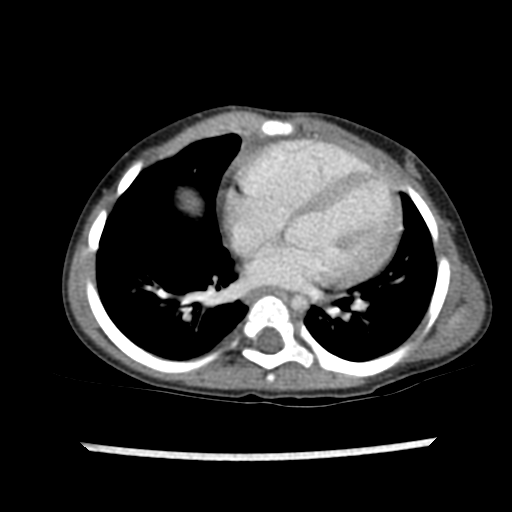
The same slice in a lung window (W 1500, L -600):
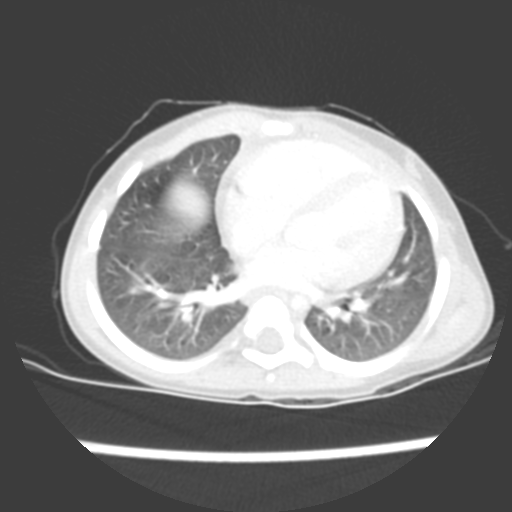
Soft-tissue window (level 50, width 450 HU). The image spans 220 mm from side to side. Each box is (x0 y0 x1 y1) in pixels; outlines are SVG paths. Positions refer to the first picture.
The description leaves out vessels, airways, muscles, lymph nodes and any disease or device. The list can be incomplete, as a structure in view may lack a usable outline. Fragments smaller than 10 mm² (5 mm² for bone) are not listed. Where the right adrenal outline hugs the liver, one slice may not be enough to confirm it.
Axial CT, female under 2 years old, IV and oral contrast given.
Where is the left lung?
Outline M404 195L417 209L431 239L435 282L427 307L410 334L389 351L359 361L346 359L317 341L304 320L314 306L332 320L348 322L356 314L366 326L370 323L364 316L370 301L362 296L363 287L387 268L398 249L405 230Z.
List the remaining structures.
- Right breast: outline M221 109H227L228 112L183 131L140 156L116 182L93 213L89 217L85 215L86 209L102 181L117 161L131 148L170 126L201 114Z
- Right lung: outline M226 134H235L241 141L219 182L215 214L221 242L233 260L235 279L218 287L214 277L204 289L183 294H173L157 283L147 284L144 288L162 300H175L178 313L185 322L192 319L195 304L206 310L239 301L247 310L242 319L208 351L187 359L162 357L131 340L106 311L96 279L100 238L118 198L143 170L172 157L193 142Z with a hole M180 184L195 188L204 197L207 208L201 218H190L173 206L171 191Z
- Liver: (177 191 201 213)
- Heart: outline M281 140H317L343 148L371 164L393 187L400 205V240L389 260L361 283L333 290L306 291L263 281L246 272L228 249L223 212L233 177L248 157Z
- Esophagus: (249 287 287 300)
- Spinal canal: outline M268 327L275 329L281 337V347L274 354H266L260 351L256 346L257 334L263 328Z
- Left breast: outline M318 116L338 120L377 134L411 154L431 176L455 212L465 234L463 245L457 246L451 240L434 205L416 180L401 164L369 143L318 120L316 118Z
- Bones: (88 211 106 249); outline M89 285L95 291L105 313L115 327L134 345L153 357L163 361L177 363H196L206 358H211L196 367L180 372L162 371L133 359L110 339L98 323L88 298Z; (118 163 141 192); outline M266 296L277 298L285 306L288 321L293 327L292 336L295 343L312 355V361L307 367L298 361L288 360L271 368H266L243 354L244 350L248 349L272 355L285 347L281 334L273 326L266 325L253 336L247 335L244 331L252 308L260 299Z; (264 121 291 134); outline M302 326H304L310 336L323 349L330 354L349 362H368L399 352L400 355L391 365L371 375L353 376L337 371L328 370L322 367L313 347L301 335Z; outline M409 188L418 194L431 212L437 227V236L435 238L412 199L408 190Z; outline M442 260H445L449 266L448 287L437 316L433 322L428 326L431 317L432 298L436 286L440 263Z
- Skin surface: outline M220 106H255L330 114L370 128L410 150L433 173L453 203L487 283L491 313L479 340L445 365L393 383L365 397L346 401L323 398L220 401L188 397L147 385L109 365L91 351L70 324L62 295L66 252L88 199L108 171L141 140L173 122Z